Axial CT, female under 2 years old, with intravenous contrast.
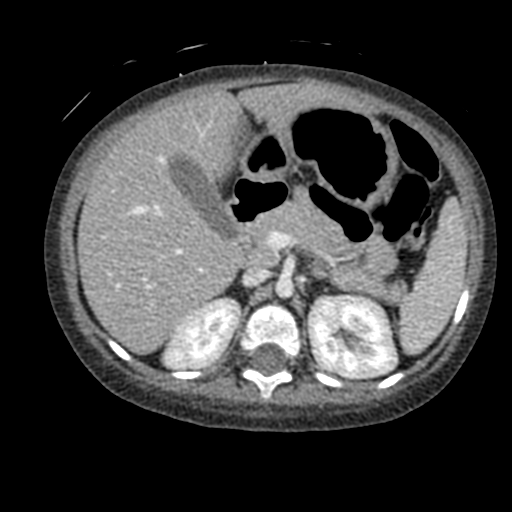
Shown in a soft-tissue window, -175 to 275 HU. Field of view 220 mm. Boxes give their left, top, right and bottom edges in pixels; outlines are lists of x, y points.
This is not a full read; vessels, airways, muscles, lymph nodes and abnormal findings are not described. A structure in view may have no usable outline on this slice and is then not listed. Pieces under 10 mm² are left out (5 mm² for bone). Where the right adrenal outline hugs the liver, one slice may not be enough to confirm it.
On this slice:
- Vertebral canal: left=253, top=343, right=287, bottom=374
- Liver: outline (286, 83) (328, 88) (368, 102) (376, 111) (367, 113) (340, 105) (312, 104) (296, 110) (286, 126) (277, 126) (240, 102) (254, 132) (229, 172) (221, 179) (216, 178) (190, 146) (179, 144) (171, 148) (158, 164) (162, 180) (217, 239) (235, 243) (244, 260) (220, 292) (188, 307) (155, 347) (144, 352) (133, 351) (98, 317) (88, 300) (80, 272) (80, 219) (86, 194) (99, 166) (133, 128) (160, 110) (214, 92) (228, 91) (239, 99) (242, 90)
- Gallbladder: outline (181, 147) (191, 150) (211, 175) (221, 198) (223, 213) (233, 229) (235, 239) (228, 241) (214, 233) (167, 180) (163, 162) (174, 150)
- Spleen: outline (452, 194) (459, 205) (466, 237) (463, 282) (453, 311) (436, 338) (421, 353) (407, 354) (399, 342) (400, 304) (420, 273) (440, 210)
- Stomach: outline (313, 106) (346, 108) (373, 116) (385, 131) (397, 165) (387, 193) (370, 206) (339, 195) (311, 165) (295, 158) (289, 159) (289, 165) (281, 176) (255, 175) (240, 167) (240, 156) (255, 137) (272, 130) (286, 129) (299, 110)
- Pancreas: outline (292, 203) (313, 210) (337, 227) (352, 246) (360, 273) (380, 282) (405, 282) (406, 291) (400, 301) (388, 305) (369, 294) (345, 291) (334, 285) (329, 280) (332, 263) (292, 234) (271, 231) (267, 238) (279, 260) (272, 267) (257, 265) (254, 260) (254, 225) (259, 219)
- Duodenum: outline (240, 173) (255, 178) (281, 178) (290, 189) (289, 201) (286, 204) (260, 216) (253, 223) (251, 229) (253, 261) (246, 266) (244, 266) (247, 262) (244, 250) (224, 208) (226, 200) (231, 196) (234, 177)
- Small bowel: outline (313, 178) (318, 179) (337, 196) (369, 211) (377, 234) (392, 248) (397, 257) (397, 265) (392, 273) (385, 277) (376, 277) (367, 271) (364, 267) (365, 250) (349, 239) (341, 228) (325, 214) (310, 204) (298, 201) (293, 197) (296, 186) (306, 186)
- Large bowel: outline (386, 115) (399, 116) (423, 133) (443, 165) (442, 178) (432, 190) (435, 209) (426, 223) (425, 241) (422, 246) (411, 251) (396, 249) (388, 242) (380, 234) (371, 213) (372, 207) (389, 195) (400, 169) (400, 161) (384, 124) (383, 117)
- Right kidney: outline (225, 297) (238, 302) (240, 318) (221, 355) (205, 367) (166, 368) (160, 361) (160, 355) (178, 322) (192, 309)
- Left kidney: outline (342, 294) (362, 296) (384, 310) (398, 360) (391, 371) (367, 379) (348, 378) (322, 367) (314, 359) (307, 331) (312, 304) (320, 295)
- Bone: left=109, top=341, right=129, bottom=359; left=173, top=371, right=200, bottom=379; left=242, top=306, right=299, bottom=355; outline (249, 369) (256, 371) (265, 377) (285, 371) (291, 376) (291, 379) (289, 381) (282, 381) (276, 384) (271, 390) (270, 394) (267, 397) (264, 397) (262, 394) (263, 392) (258, 385) (254, 381) (248, 379) (243, 375) (243, 373); left=316, top=373, right=341, bottom=386; left=378, top=373, right=402, bottom=387; left=454, top=290, right=468, bottom=322
- Body surface (skin): outline (255, 63) (330, 67) (362, 74) (393, 86) (441, 116) (469, 148) (483, 173) (493, 205) (497, 242) (495, 281) (485, 321) (469, 354) (450, 381) (431, 399) (400, 417) (362, 427) (307, 432) (246, 431) (188, 423) (139, 407) (107, 389) (79, 359) (58, 323) (46, 284) (44, 235) (56, 182) (78, 142) (115, 107) (148, 87) (199, 68)